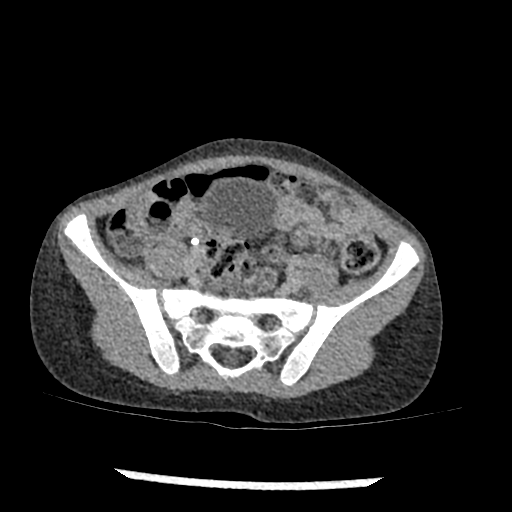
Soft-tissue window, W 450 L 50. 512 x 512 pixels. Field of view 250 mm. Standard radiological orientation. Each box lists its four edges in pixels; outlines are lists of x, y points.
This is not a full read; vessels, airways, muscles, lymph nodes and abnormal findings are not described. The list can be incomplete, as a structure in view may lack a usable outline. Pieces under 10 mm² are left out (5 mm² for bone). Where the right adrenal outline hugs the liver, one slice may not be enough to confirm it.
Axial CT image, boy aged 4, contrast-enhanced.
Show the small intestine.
Outline (175, 176) (181, 178) (189, 192) (190, 208) (194, 220) (188, 228) (186, 237) (169, 237) (157, 243) (151, 243) (145, 233) (127, 222) (128, 201) (157, 182); outline (322, 184) (332, 186) (349, 196) (371, 230) (352, 235) (338, 242) (331, 238) (312, 237) (302, 223) (297, 223) (287, 231) (274, 227) (276, 200) (279, 197) (294, 196) (312, 206) (318, 200) (319, 187); about 15.9 cm² on this slice.
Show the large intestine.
Outline (121, 206) (125, 206) (127, 209) (125, 220) (126, 224) (130, 228) (143, 234) (148, 239) (149, 248) (141, 255) (129, 258) (119, 257) (108, 244) (105, 235) (106, 224) (111, 214); outline (241, 163) (260, 163) (266, 165) (271, 172) (284, 171) (312, 180) (317, 184) (317, 198) (314, 203) (310, 204) (294, 194) (277, 195) (268, 184) (252, 177) (221, 176) (210, 184) (203, 195) (200, 207) (201, 217) (197, 217) (192, 207) (190, 190) (183, 176) (189, 172) (202, 173); outline (197, 221) (206, 222) (242, 240) (262, 238) (273, 229) (285, 232) (291, 256) (280, 269) (274, 287) (255, 297) (227, 297) (206, 291) (195, 275) (203, 247) (201, 240) (190, 233) (192, 225); left=290, top=225, right=309, bottom=251; outline (367, 233) (373, 235) (375, 244) (379, 251) (379, 261) (373, 268) (362, 273) (348, 273) (341, 267) (340, 264) (340, 248) (342, 244) (350, 238); about 26.7 cm² on this slice.
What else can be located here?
Urinary bladder: outline (222, 178) (250, 179) (269, 187) (274, 195) (274, 208) (271, 227) (267, 233) (258, 237) (243, 238) (204, 218) (202, 208) (204, 198) (211, 185); about 8.5 cm² on this slice
Skeleton: outline (80, 214) (86, 218) (96, 249) (113, 271) (132, 286) (139, 289) (153, 288) (156, 291) (161, 316) (171, 335) (177, 355) (178, 367) (175, 372) (167, 373) (156, 361) (135, 306) (123, 288) (83, 253) (64, 232) (67, 224); outline (164, 289) (194, 291) (222, 300) (285, 298) (311, 305) (312, 314) (302, 329) (291, 333) (293, 340) (275, 359) (268, 359) (260, 367) (253, 367) (237, 376) (224, 377) (184, 343) (182, 333) (176, 327) (178, 320) (170, 317) (164, 309) (161, 294) with a hole (201, 305) (216, 309) (221, 315) (205, 326) (197, 324) (188, 314) with a hole (261, 313) (273, 313) (282, 325) (273, 331) (261, 330) (252, 319) (255, 314) with a hole (214, 343) (231, 347) (249, 345) (257, 353) (244, 366) (230, 369) (211, 356) (209, 347); outline (403, 241) (413, 248) (418, 261) (403, 277) (389, 287) (365, 299) (345, 313) (333, 326) (307, 369) (292, 384) (285, 384) (281, 380) (282, 370) (294, 348) (313, 324) (317, 307) (319, 305) (339, 306) (350, 302) (368, 290) (386, 272)
Outer skin contour: outline (231, 138) (283, 142) (313, 152) (397, 211) (424, 239) (439, 288) (441, 340) (428, 383) (405, 407) (370, 417) (297, 424) (268, 423) (231, 413) (142, 409) (80, 395) (61, 384) (42, 362) (32, 337) (30, 290) (42, 242) (58, 214) (86, 194) (153, 170) (203, 144)